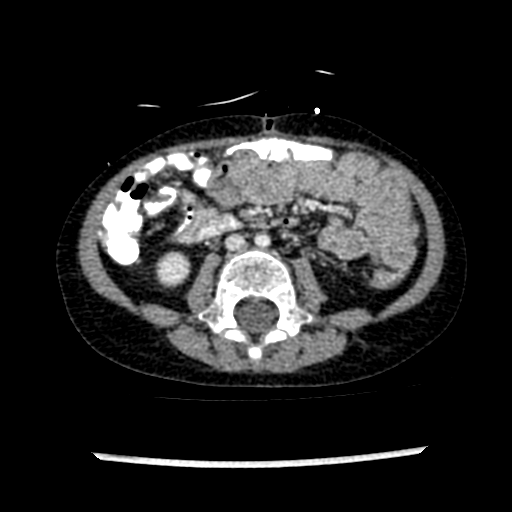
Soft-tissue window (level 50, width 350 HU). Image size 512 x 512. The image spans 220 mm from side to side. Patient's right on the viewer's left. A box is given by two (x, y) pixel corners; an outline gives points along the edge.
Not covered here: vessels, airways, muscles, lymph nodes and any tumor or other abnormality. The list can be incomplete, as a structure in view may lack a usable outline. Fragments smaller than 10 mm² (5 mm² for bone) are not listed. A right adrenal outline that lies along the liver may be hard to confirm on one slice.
Pediatric CT, axial slice, 2-year-old male, IV contrast given.
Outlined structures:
| Organ or tissue | Where |
|---|---|
| Large intestine | outline (189, 150) (203, 150) (213, 160) (206, 187) (200, 187) (192, 181) (191, 171) (179, 171) (173, 165) (150, 179) (148, 182) (152, 188) (160, 184) (176, 187) (176, 202) (153, 217) (146, 215) (143, 206) (137, 210) (144, 218) (139, 256) (127, 266) (119, 264) (101, 248) (96, 238) (98, 222) (113, 194) (122, 181) (143, 163) (164, 154); (173, 203)-(194, 237); outline (271, 137) (285, 137) (303, 144) (332, 148) (334, 150) (334, 156) (328, 161) (298, 161) (286, 159) (281, 163) (276, 163) (267, 158) (261, 160) (251, 149) (239, 149) (228, 157) (225, 158) (223, 156) (223, 150) (233, 144); (250, 216)-(300, 228); outline (379, 265) (383, 266) (390, 272) (396, 272) (401, 267) (408, 267) (410, 269) (405, 278) (397, 285) (389, 289) (378, 289) (371, 284) (370, 279) (372, 277) (372, 270) (374, 267) |
| Right kidney | outline (174, 250) (181, 251) (187, 256) (191, 268) (185, 282) (175, 287) (167, 287) (161, 284) (158, 280) (156, 272) (156, 262) (163, 254) |
| Small intestine | outline (244, 150) (251, 151) (261, 162) (270, 160) (276, 164) (287, 160) (331, 162) (348, 151) (360, 151) (379, 159) (383, 168) (397, 170) (406, 178) (413, 215) (419, 226) (413, 244) (416, 249) (413, 262) (392, 268) (380, 262) (374, 264) (368, 252) (355, 259) (341, 259) (332, 251) (318, 248) (317, 237) (328, 223) (327, 217) (334, 214) (350, 228) (358, 206) (351, 200) (322, 200) (296, 191) (286, 204) (245, 202) (227, 209) (243, 224) (240, 229) (192, 245) (175, 243) (195, 215) (195, 204) (192, 201) (182, 203) (178, 195) (180, 190) (193, 192) (206, 204) (217, 207) (216, 201) (205, 193) (214, 166) |
| Skeleton | outline (250, 251) (268, 254) (283, 265) (293, 289) (295, 306) (311, 315) (312, 321) (309, 324) (304, 323) (294, 335) (286, 332) (284, 339) (266, 343) (266, 336) (278, 328) (280, 314) (276, 303) (263, 295) (251, 293) (235, 303) (232, 315) (236, 322) (234, 329) (244, 337) (240, 341) (225, 336) (226, 332) (232, 329) (230, 327) (216, 332) (208, 322) (202, 321) (198, 316) (202, 310) (216, 303) (218, 284) (224, 268) (236, 256); (250, 348)-(259, 357) |
| Outer skin contour | outline (298, 112) (330, 114) (367, 128) (419, 161) (446, 192) (463, 233) (466, 279) (459, 307) (444, 331) (418, 353) (383, 373) (353, 383) (322, 388) (191, 385) (133, 371) (93, 349) (68, 315) (56, 272) (56, 249) (62, 226) (89, 183) (134, 147) (184, 122) (227, 113) (274, 116) |